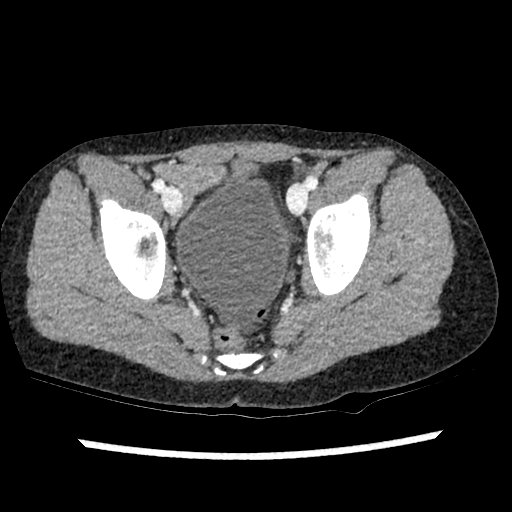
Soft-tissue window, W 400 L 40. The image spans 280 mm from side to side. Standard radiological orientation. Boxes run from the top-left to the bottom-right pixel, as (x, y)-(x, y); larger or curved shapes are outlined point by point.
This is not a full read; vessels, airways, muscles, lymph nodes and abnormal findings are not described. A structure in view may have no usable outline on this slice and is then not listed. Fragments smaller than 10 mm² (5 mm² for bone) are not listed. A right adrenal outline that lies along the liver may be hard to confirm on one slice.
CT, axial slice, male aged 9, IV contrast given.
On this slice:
The small intestine is at outline (236, 157) (248, 162) (258, 163) (259, 172) (254, 176) (237, 177) (224, 181) (196, 196) (187, 212) (171, 229) (169, 220) (181, 207) (184, 193) (179, 187) (157, 175) (151, 169) (151, 166) (160, 161) (182, 164) (219, 164) (229, 162). Urinary bladder at outline (245, 178) (260, 178) (269, 183) (285, 229) (288, 257) (279, 291) (267, 305) (232, 311) (213, 307) (198, 294) (178, 267) (175, 244) (180, 223) (202, 201) (222, 185). Rectum at outline (220, 325) (234, 328) (243, 335) (246, 341) (246, 345) (242, 351) (236, 353) (224, 353) (214, 348) (212, 342) (212, 330) (216, 326). The large intestine is at (248, 308)-(270, 323). Skeleton at outline (104, 200) (113, 200) (124, 209) (150, 216) (162, 232) (165, 243) (164, 276) (160, 288) (151, 298) (135, 296) (118, 279) (106, 257) (100, 217); (214, 368)-(225, 375); outline (228, 354) (258, 354) (260, 355) (260, 357) (245, 367) (235, 368) (224, 364) (218, 359) (219, 356); (254, 366)-(262, 373); outline (355, 194) (362, 195) (368, 203) (370, 229) (367, 250) (359, 269) (348, 284) (337, 293) (327, 295) (317, 288) (311, 274) (307, 251) (308, 228) (319, 209) (343, 203). Outer skin contour at outline (249, 123) (376, 134) (402, 144) (441, 171) (460, 192) (473, 214) (495, 272) (498, 290) (495, 320) (479, 347) (459, 363) (423, 381) (388, 391) (352, 394) (331, 403) (302, 409) (201, 409) (162, 405) (74, 385) (31, 369) (18, 349) (1, 298) (0, 271) (1, 220) (25, 184) (64, 152) (97, 138) (185, 126).